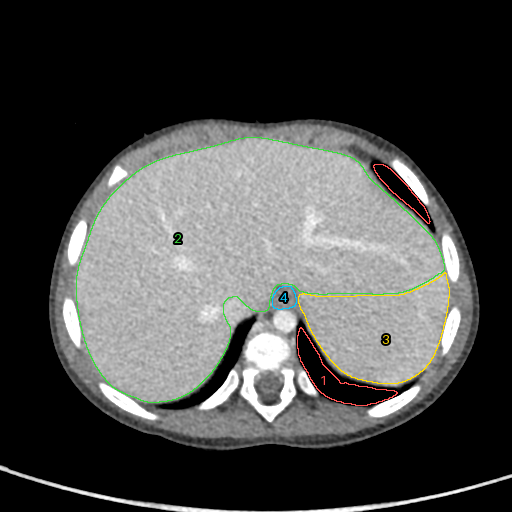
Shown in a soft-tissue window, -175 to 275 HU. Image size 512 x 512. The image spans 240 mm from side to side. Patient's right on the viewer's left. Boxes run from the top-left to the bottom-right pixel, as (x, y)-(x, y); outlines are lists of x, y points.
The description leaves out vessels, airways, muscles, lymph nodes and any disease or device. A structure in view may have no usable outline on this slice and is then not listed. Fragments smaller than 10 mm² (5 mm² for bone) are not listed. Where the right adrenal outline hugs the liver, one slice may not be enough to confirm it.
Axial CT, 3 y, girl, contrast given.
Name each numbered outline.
1: left lung
2: liver
3: spleen
4: esophagus
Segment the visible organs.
Spinal canal: outline (266, 373) (275, 374) (281, 382) (281, 391) (279, 396) (276, 399) (270, 401) (263, 400) (254, 387) (256, 381)
Right lung: outline (250, 320) (251, 325) (245, 336) (237, 360) (228, 372) (223, 382) (202, 401) (193, 405) (182, 407) (177, 406) (181, 401) (189, 398) (198, 392) (211, 379) (222, 362) (236, 329) (241, 324)
Left lung: outline (300, 327) (319, 354) (322, 363) (341, 383) (346, 382) (376, 389) (394, 390) (397, 393) (388, 399) (367, 405) (343, 403) (325, 396) (316, 388) (300, 361) (297, 348) (297, 335); outline (374, 164) (383, 164) (387, 166) (408, 186) (424, 206) (429, 217) (429, 223) (427, 223) (412, 208) (388, 188) (375, 172) (373, 167)
Esophagus: outline (282, 286) (291, 286) (295, 293) (296, 303) (294, 306) (289, 308) (277, 309) (272, 306) (272, 297) (275, 291)
Liver: outline (244, 137) (268, 138) (354, 158) (368, 176) (432, 236) (441, 253) (444, 270) (428, 281) (398, 293) (318, 294) (299, 291) (291, 284) (282, 283) (273, 289) (265, 311) (252, 310) (236, 296) (229, 297) (223, 304) (223, 313) (230, 326) (229, 342) (215, 368) (196, 388) (176, 399) (159, 402) (147, 402) (127, 395) (112, 387) (95, 366) (78, 316) (76, 275) (94, 220) (109, 196) (142, 167) (168, 156)
Spleen: outline (444, 272) (449, 297) (435, 353) (422, 371) (398, 383) (366, 381) (341, 371) (316, 341) (298, 303) (298, 296) (302, 293) (316, 296) (403, 294) (427, 284)
Bones: outline (67, 298) (73, 302) (76, 309) (78, 324) (80, 328) (79, 346) (77, 346) (71, 339) (65, 326) (63, 318) (63, 305); outline (82, 220) (86, 224) (86, 235) (77, 260) (73, 264) (71, 264) (67, 254) (68, 245) (74, 229); outline (102, 383) (127, 396) (141, 408) (153, 414) (156, 417) (154, 419) (149, 419) (146, 417) (136, 415) (121, 408) (104, 394) (100, 387) (100, 384); (108, 166)-(127, 185); outline (232, 370) (235, 371) (237, 374) (238, 380) (235, 388) (221, 403) (207, 409) (200, 408) (201, 405) (225, 382); outline (266, 332) (279, 336) (284, 340) (289, 348) (289, 354) (279, 363) (277, 368) (260, 370) (254, 376) (253, 387) (257, 394) (257, 400) (263, 406) (274, 406) (281, 402) (280, 393) (284, 386) (284, 375) (281, 371) (284, 368) (293, 371) (292, 383) (295, 390) (291, 400) (271, 421) (267, 420) (241, 393) (244, 383) (243, 371) (249, 367) (256, 367) (256, 364) (253, 361) (249, 361) (246, 357) (245, 352) (248, 343) (255, 336); (299, 371)-(315, 393); outline (415, 386) (419, 387) (417, 393) (400, 408) (391, 413) (379, 417) (371, 416) (369, 414) (368, 412) (377, 405) (390, 400); outline (395, 160) (399, 161) (408, 168) (418, 179) (427, 196) (427, 203) (425, 203) (415, 193) (394, 168) (392, 163); outline (453, 308) (456, 308) (459, 312) (460, 320) (456, 334) (449, 349) (445, 353) (443, 353) (443, 346) (441, 340) (447, 317); outline (444, 235) (447, 235) (451, 239) (458, 257) (459, 272) (455, 281) (453, 281) (448, 275) (445, 265) (442, 250) (442, 238)
Skin surface: outline (198, 118) (255, 122) (317, 118) (349, 124) (390, 142) (431, 183) (457, 223) (467, 247) (477, 283) (479, 319) (475, 338) (461, 368) (428, 407) (388, 431) (342, 447) (299, 449) (259, 445) (233, 451) (208, 451) (179, 445) (125, 425) (99, 409) (74, 384) (54, 346) (48, 313) (52, 270) (66, 225) (86, 189) (121, 150) (155, 130)